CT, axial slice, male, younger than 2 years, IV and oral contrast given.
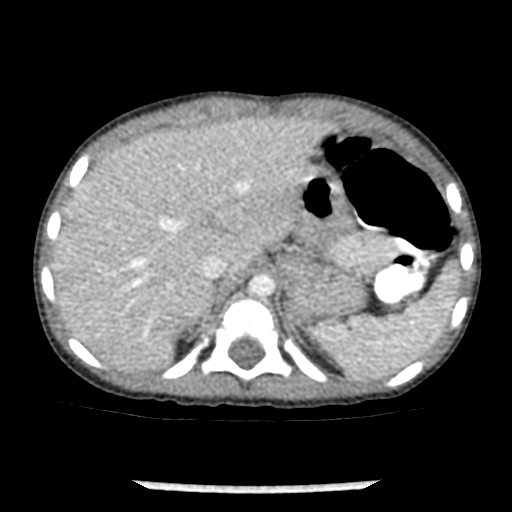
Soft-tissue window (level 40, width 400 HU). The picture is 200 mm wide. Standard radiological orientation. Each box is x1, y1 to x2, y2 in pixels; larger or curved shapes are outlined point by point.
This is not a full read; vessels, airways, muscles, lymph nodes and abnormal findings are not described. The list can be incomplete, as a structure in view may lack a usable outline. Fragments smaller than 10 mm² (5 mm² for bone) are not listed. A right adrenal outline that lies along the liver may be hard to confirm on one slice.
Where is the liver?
Outline [253, 115, 317, 117, 331, 120, 339, 126, 319, 137, 297, 175, 296, 215, 290, 230, 283, 238, 243, 263, 205, 255, 200, 270, 211, 280, 212, 292, 179, 332, 171, 363, 152, 373, 129, 373, 117, 369, 75, 337, 60, 310, 54, 260, 63, 213, 70, 196, 96, 165, 150, 132, 196, 127].
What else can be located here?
Spinal canal: x1=231 y1=342 x2=261 y2=367
Spleen: outline [453, 258, 459, 266, 459, 283, 447, 322, 436, 341, 401, 369, 379, 379, 354, 381, 314, 337, 313, 331, 322, 324, 337, 324, 350, 330, 359, 319, 385, 319, 401, 314, 429, 291, 444, 266]
Stomach: outline [284, 254, 291, 254, 322, 266, 335, 268, 356, 277, 365, 288, 364, 305, 358, 310, 344, 315, 328, 315, 295, 308, 291, 303, 295, 282, 280, 262, 280, 258]; outline [313, 165, 325, 168, 335, 177, 354, 223, 349, 229, 335, 229, 325, 233, 317, 241, 307, 242, 301, 237, 297, 228, 301, 219, 298, 183, 302, 171]
Small intestine: x1=324 y1=232 x2=394 y2=273
Large intestine: outline [334, 132, 360, 133, 402, 153, 435, 180, 451, 214, 453, 242, 448, 254, 435, 265, 420, 291, 398, 303, 384, 303, 374, 289, 376, 274, 396, 251, 395, 242, 388, 235, 368, 229, 358, 220, 340, 178, 322, 155, 322, 139]
Right adrenal gland: outline [215, 294, 210, 312, 203, 327, 197, 334, 187, 341, 203, 320, 202, 316, 197, 319, 199, 314, 208, 305]
Left adrenal gland: outline [285, 303, 290, 314, 307, 330, 295, 324, 293, 325, 305, 343, 306, 347, 298, 340, 288, 322, 284, 306]
Bones: x1=41 y1=268 x2=54 y2=300; x1=47 y1=212 x2=60 y2=239; x1=69 y1=339 x2=99 y2=366; x1=70 y1=156 x2=87 y2=186; outline [205, 338, 207, 339, 206, 344, 200, 348, 195, 356, 194, 363, 184, 374, 174, 378, 164, 377, 164, 374, 170, 368, 184, 359, 200, 344, 202, 344]; outline [248, 299, 259, 302, 271, 315, 272, 329, 277, 334, 276, 347, 281, 359, 290, 368, 290, 372, 286, 376, 282, 373, 265, 371, 246, 379, 228, 370, 210, 370, 205, 373, 202, 369, 202, 365, 212, 356, 216, 347, 216, 331, 224, 326, 222, 323, 224, 314, 233, 303] with a hole [244, 333, 256, 337, 266, 352, 264, 358, 248, 371, 238, 367, 227, 355, 230, 343]; outline [287, 340, 290, 340, 306, 359, 323, 374, 325, 377, 323, 381, 316, 380, 301, 370, 292, 355, 284, 346]; x1=388 y1=362 x2=421 y2=385; x1=447 y1=184 x2=461 y2=212; x1=452 y1=298 x2=466 y2=326; x1=460 y1=244 x2=473 y2=269
Skin surface: outline [210, 90, 263, 94, 318, 91, 358, 98, 410, 122, 449, 162, 465, 190, 477, 228, 481, 253, 480, 281, 470, 320, 459, 343, 445, 362, 420, 384, 390, 399, 344, 407, 311, 410, 188, 407, 127, 399, 107, 393, 78, 376, 54, 351, 36, 305, 33, 252, 42, 210, 60, 172, 84, 140, 117, 116, 160, 99]